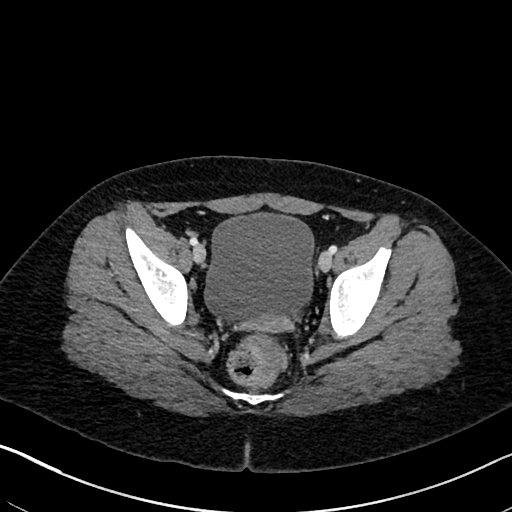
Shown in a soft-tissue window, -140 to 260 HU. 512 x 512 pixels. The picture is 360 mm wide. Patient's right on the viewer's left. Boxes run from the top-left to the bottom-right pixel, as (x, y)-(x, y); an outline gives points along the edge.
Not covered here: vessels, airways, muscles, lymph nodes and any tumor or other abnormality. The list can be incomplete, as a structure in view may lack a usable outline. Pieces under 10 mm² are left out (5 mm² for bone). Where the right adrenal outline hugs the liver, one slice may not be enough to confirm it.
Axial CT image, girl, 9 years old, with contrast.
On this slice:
[{"structure": "urinary bladder", "location": ["outline (256, 213) (291, 216) (311, 230) (314, 240) (312, 292) (306, 304) (290, 317) (266, 315) (231, 321) (211, 313) (204, 300) (212, 234) (218, 225) (230, 218)"], "area": "50.5 cm²"},
{"structure": "rectum", "location": ["outline (255, 332) (262, 332) (273, 337) (282, 346) (287, 358) (285, 369) (278, 374) (270, 387) (264, 389) (252, 389) (237, 384) (231, 379) (227, 370) (227, 362) (231, 354) (249, 334)"], "area": "12.8 cm²"},
{"structure": "uterus and cervix", "location": ["(238, 317)-(295, 333)"], "area": "3.5 cm²"},
{"structure": "bones", "location": ["outline (128, 228) (138, 236) (155, 256) (175, 268) (183, 276) (187, 289) (187, 305) (185, 317) (181, 323) (171, 324) (168, 322) (155, 308) (146, 293) (129, 253) (126, 240) (126, 230)", "outline (224, 390) (237, 394) (247, 394) (250, 396) (274, 396) (278, 394) (281, 395) (274, 399) (264, 399) (256, 403) (251, 403) (246, 399) (234, 398) (228, 395)", "outline (381, 247) (391, 251) (376, 300) (364, 322) (355, 332) (345, 336) (338, 335) (330, 318) (329, 304) (332, 286) (342, 272) (368, 262)"]},
{"structure": "skin surface", "location": ["outline (198, 156) (249, 156) (317, 162) (395, 184) (442, 208) (511, 269) (511, 408) (434, 445) (391, 459) (319, 473) (263, 475) (251, 471) (202, 471) (177, 463) (139, 459) (1, 401) (1, 275) (60, 214) (95, 185) (141, 166)"]}]